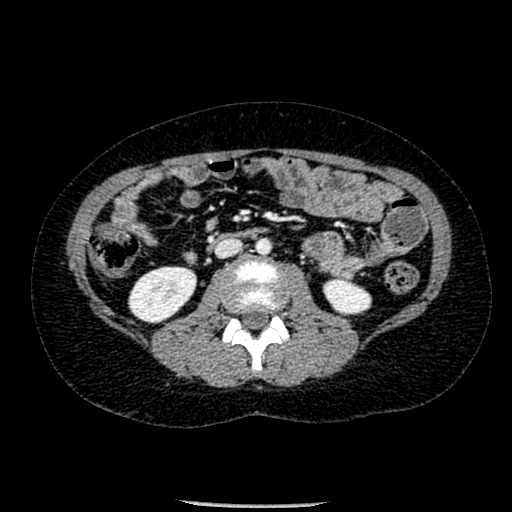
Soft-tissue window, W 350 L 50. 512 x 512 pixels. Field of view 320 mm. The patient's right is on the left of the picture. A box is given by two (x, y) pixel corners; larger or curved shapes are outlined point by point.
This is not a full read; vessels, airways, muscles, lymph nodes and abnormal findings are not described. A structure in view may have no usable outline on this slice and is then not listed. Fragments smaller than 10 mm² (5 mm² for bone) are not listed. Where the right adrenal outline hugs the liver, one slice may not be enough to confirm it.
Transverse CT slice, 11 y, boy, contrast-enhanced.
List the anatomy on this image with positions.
The large bowel is at (89, 223)-(140, 278); (384, 261)-(420, 293). The small bowel is at outline (284, 155) (300, 158) (312, 169) (321, 165) (358, 172) (371, 180) (401, 188) (423, 209) (428, 221) (425, 236) (413, 249) (368, 265) (352, 278) (328, 273) (319, 269) (305, 254) (301, 246) (304, 238) (316, 232) (334, 231) (343, 242) (347, 255) (362, 258) (379, 236) (380, 224) (321, 217) (285, 207) (265, 169) (250, 173) (239, 167) (229, 179) (210, 175) (195, 186) (186, 186) (177, 177) (168, 175) (143, 189) (135, 201) (137, 217) (156, 238) (157, 245) (148, 245) (132, 230) (112, 219) (115, 197) (161, 170) (229, 157) (276, 159); (180, 190)-(200, 208); (182, 252)-(196, 263); (207, 216)-(219, 230). Right kidney: outline (163, 267) (183, 267) (190, 270) (195, 276) (193, 292) (166, 319) (158, 322) (139, 319) (134, 316) (128, 305) (130, 291) (144, 274). The duodenum is at outline (253, 226) (263, 227) (267, 230) (263, 233) (254, 233) (248, 236) (225, 237) (221, 239) (211, 251) (208, 252) (206, 250) (206, 247) (209, 243) (216, 237) (222, 234) (240, 231). Left kidney at (323, 279)-(371, 314). Bone at outline (275, 317) (277, 317) (282, 322) (287, 331) (287, 337) (280, 343) (269, 343) (260, 355) (261, 368) (257, 370) (253, 369) (253, 358) (251, 353) (244, 345) (240, 343) (224, 341) (224, 332) (228, 324) (232, 320) (236, 320) (242, 330) (248, 333) (252, 339) (257, 340) (261, 337) (262, 333) (270, 326) (272, 319); (237, 262)-(275, 281); (249, 292)-(268, 300). Body surface (skin): outline (257, 101) (314, 104) (383, 126) (431, 157) (467, 198) (485, 246) (491, 281) (491, 313) (485, 335) (472, 361) (459, 379) (435, 399) (412, 409) (345, 422) (301, 423) (251, 416) (206, 427) (169, 428) (128, 419) (91, 404) (68, 386) (50, 362) (34, 321) (30, 276) (38, 233) (60, 192) (96, 157) (130, 134) (205, 108).